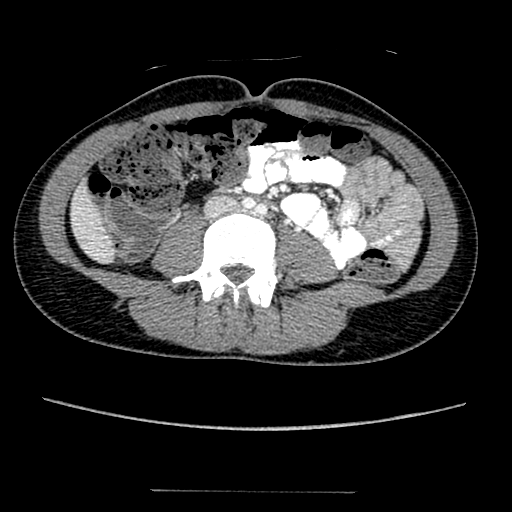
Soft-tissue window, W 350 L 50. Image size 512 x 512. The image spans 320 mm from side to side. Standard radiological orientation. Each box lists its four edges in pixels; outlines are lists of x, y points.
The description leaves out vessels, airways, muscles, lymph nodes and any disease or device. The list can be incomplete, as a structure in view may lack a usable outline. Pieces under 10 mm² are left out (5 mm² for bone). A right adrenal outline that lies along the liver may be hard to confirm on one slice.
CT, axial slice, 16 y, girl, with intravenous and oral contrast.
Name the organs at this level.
Liver, small intestine and large intestine.
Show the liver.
Outline (84, 176) (87, 177) (89, 193) (113, 244) (114, 259) (110, 263) (101, 263) (86, 254) (78, 244) (71, 226) (70, 207) (72, 198).
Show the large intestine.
Outline (250, 102) (261, 104) (270, 112) (263, 126) (245, 146) (246, 172) (241, 182) (235, 185) (211, 183) (184, 162) (185, 185) (180, 199) (180, 215) (162, 232) (149, 257) (134, 263) (119, 260) (116, 244) (89, 185) (90, 171) (102, 150) (148, 122) (178, 122); outline (322, 118) (332, 119) (361, 129) (369, 140) (371, 152) (356, 163) (348, 163) (328, 153) (313, 152) (304, 149) (300, 145) (298, 138) (301, 127) (310, 120); outline (369, 247) (379, 247) (383, 249) (396, 263) (400, 271) (396, 282) (392, 284) (376, 284) (365, 280) (345, 279) (341, 277) (342, 273) (352, 261) (362, 251).
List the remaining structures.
- Small intestine: outline (275, 109) (305, 118) (297, 133) (297, 141) (305, 152) (329, 156) (347, 165) (360, 164) (371, 156) (381, 156) (394, 170) (400, 169) (405, 180) (417, 188) (425, 212) (420, 223) (421, 239) (406, 271) (402, 271) (379, 245) (365, 247) (340, 270) (325, 247) (281, 209) (281, 202) (286, 196) (310, 192) (317, 194) (335, 215) (342, 196) (334, 186) (324, 182) (279, 181) (261, 193) (251, 193) (242, 188) (248, 174) (248, 147)
- Skeleton: outline (234, 213) (261, 220) (272, 233) (275, 243) (273, 270) (276, 282) (266, 307) (251, 300) (247, 285) (238, 287) (254, 273) (252, 267) (241, 262) (224, 264) (219, 269) (237, 289) (239, 294) (236, 302) (234, 289) (227, 283) (223, 285) (221, 294) (217, 297) (212, 294) (205, 300) (196, 279) (172, 280) (191, 274) (199, 268) (203, 259) (206, 231) (220, 218)
- Outer skin contour: outline (194, 74) (228, 76) (254, 92) (289, 78) (331, 82) (379, 106) (444, 160) (465, 191) (473, 211) (477, 261) (462, 305) (439, 332) (400, 355) (359, 365) (282, 365) (245, 359) (185, 359) (137, 353) (87, 341) (56, 325) (32, 302) (16, 269) (13, 232) (20, 202) (36, 172) (68, 139) (92, 122) (156, 86)